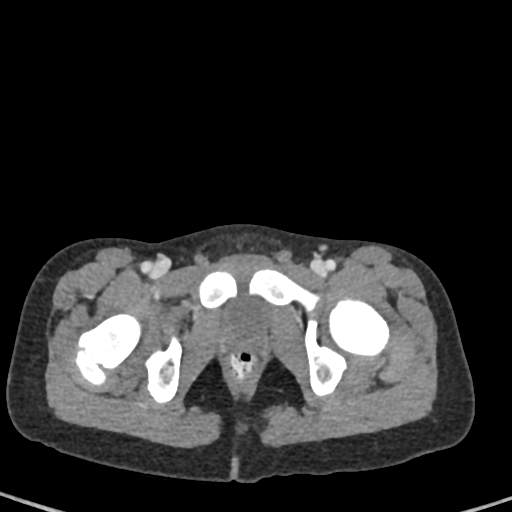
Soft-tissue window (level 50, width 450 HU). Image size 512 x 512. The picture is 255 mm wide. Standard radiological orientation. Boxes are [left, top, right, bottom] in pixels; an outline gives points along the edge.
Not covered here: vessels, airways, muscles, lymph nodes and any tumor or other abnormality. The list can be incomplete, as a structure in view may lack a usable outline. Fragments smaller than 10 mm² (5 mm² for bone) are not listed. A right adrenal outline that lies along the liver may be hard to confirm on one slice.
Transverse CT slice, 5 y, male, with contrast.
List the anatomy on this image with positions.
- Urinary bladder: [221, 297, 266, 350]
- Rectum: [228, 350, 258, 386]
- Right proximal femur: outline 119,314 134,317 139,324 140,335 133,349 117,365 111,368 101,367 104,380 101,383 93,383 82,374 77,364 79,340 85,333
- Left proximal femur: outline 346,300 359,300 366,303 385,323 388,330 387,341 384,347 377,353 366,355 348,351 338,345 332,337 329,325 331,313 338,304
- Other bones: [146, 337, 181, 402]; [199, 271, 236, 308]; outline 266,269 279,272 303,289 317,296 318,299 313,308 308,310 297,299 293,299 286,304 278,305 270,302 258,293 250,293 249,285 254,274 257,271; outline 310,320 316,322 316,343 320,347 324,346 339,354 346,364 334,389 330,393 321,396 314,392 310,383 309,362 305,345 305,335
- Outer skin contour: outline 228,224 255,224 313,236 379,242 405,250 423,261 437,276 449,298 471,373 474,413 465,435 446,449 392,467 333,475 295,475 252,484 192,483 135,475 71,459 23,436 10,418 4,389 22,306 43,265 60,250 83,240 117,237 153,242